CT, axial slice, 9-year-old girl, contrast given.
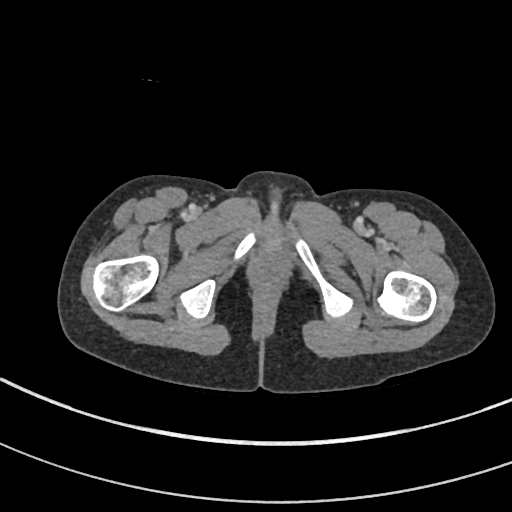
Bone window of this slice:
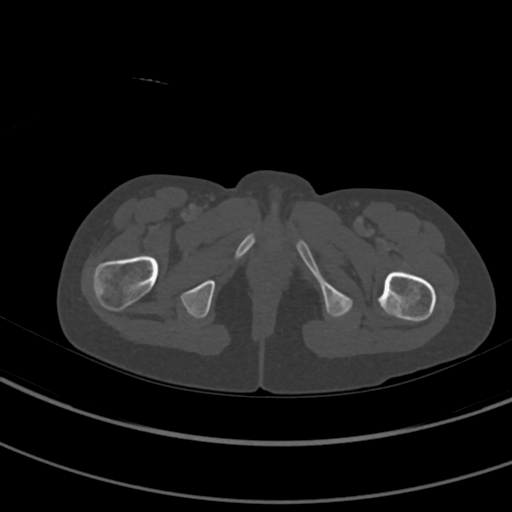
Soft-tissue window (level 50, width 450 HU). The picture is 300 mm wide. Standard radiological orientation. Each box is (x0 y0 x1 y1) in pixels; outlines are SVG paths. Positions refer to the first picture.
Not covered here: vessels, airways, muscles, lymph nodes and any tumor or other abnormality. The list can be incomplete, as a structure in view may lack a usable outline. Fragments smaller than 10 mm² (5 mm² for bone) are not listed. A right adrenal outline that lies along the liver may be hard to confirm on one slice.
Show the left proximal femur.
Outline M391 271H405L415 274L433 286L436 292V304L429 317L422 321H409L390 315L382 309L377 299L383 291L384 279Z; 8.0 cm².
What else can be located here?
Right proximal femur: outline M142 254L153 256L159 268L157 279L150 291L121 311H111L102 307L96 299L93 288L95 267L107 260Z; 9.9 cm²
Other bones: outline M206 280H213L215 282V287L209 310L203 317H194L187 311L182 303L180 296L184 292L194 288Z; (235 233 255 258); outline M300 240H302L307 245L321 276L339 292L351 299V307L344 314L335 317L326 311L324 297L320 284L302 259L296 247V244Z
Skin surface: outline M260 171L292 174L321 192L356 188L400 190L422 196L439 206L470 240L489 275L495 310L484 339L472 351L451 361L377 385L324 393L230 392L176 385L106 363L83 352L68 339L58 316L60 274L74 235L103 199L124 183L141 176H184L229 186Z